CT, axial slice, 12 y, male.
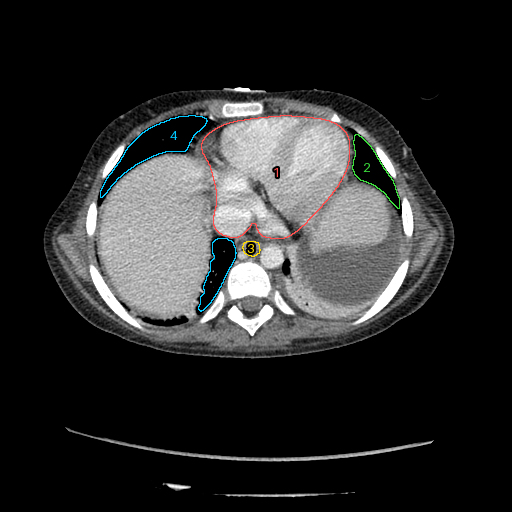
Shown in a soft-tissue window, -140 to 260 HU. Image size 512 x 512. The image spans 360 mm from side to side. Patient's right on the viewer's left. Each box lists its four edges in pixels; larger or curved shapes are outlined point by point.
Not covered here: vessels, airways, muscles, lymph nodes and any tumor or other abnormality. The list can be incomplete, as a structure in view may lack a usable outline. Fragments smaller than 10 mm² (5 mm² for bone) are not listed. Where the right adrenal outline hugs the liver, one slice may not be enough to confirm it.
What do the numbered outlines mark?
1: heart
2: left lung
3: esophagus
4: right lung
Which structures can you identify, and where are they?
Liver at outline (168, 153) (193, 156) (204, 167) (209, 194) (209, 251) (203, 278) (190, 309) (178, 314) (155, 315) (132, 305) (113, 285) (101, 257) (99, 225) (108, 196) (119, 180) (141, 164); outline (349, 182) (369, 184) (387, 197) (389, 228) (386, 237) (374, 246) (344, 246) (312, 255) (310, 240) (319, 218) (335, 195). Right lung: outline (188, 115) (202, 116) (207, 121) (193, 136) (185, 151) (166, 151) (136, 164) (119, 177) (107, 192) (100, 197) (100, 190) (106, 178) (127, 147) (142, 132) (170, 118); outline (217, 238) (227, 238) (233, 242) (236, 252) (235, 258) (217, 293) (211, 302) (203, 310) (200, 311) (198, 309) (200, 296) (204, 292) (203, 285) (210, 270) (210, 261) (214, 257) (212, 253) (212, 242). Heart: outline (280, 115) (321, 118) (339, 125) (349, 139) (346, 171) (322, 206) (291, 235) (265, 237) (254, 223) (238, 237) (222, 235) (213, 225) (216, 190) (210, 166) (202, 153) (202, 140) (209, 132) (229, 122). Spinal canal at outline (247, 296) (252, 296) (259, 300) (259, 306) (256, 310) (248, 311) (241, 306) (241, 300). The esophagus is at outline (246, 241) (258, 242) (260, 249) (259, 253) (254, 256) (244, 253) (242, 246) (243, 243). Left lung at outline (355, 134) (361, 136) (371, 146) (383, 167) (393, 180) (399, 197) (399, 208) (397, 208) (382, 191) (374, 185) (360, 180) (354, 174) (352, 165) (355, 155) (353, 144). The bones are at outline (91, 204) (95, 205) (96, 224) (93, 232) (89, 234) (86, 230) (86, 218); outline (91, 266) (93, 266) (97, 270) (113, 296) (126, 313) (139, 324) (139, 326) (135, 326) (123, 319) (106, 303) (93, 282) (90, 273); outline (121, 146) (123, 147) (123, 150) (119, 158) (107, 174) (104, 176) (102, 173) (105, 165) (114, 152); outline (220, 292) (223, 294) (224, 299) (221, 308) (213, 317) (206, 321) (202, 321) (205, 314) (216, 301); outline (243, 103) (258, 103) (261, 105) (261, 112) (238, 116) (224, 115) (222, 109) (225, 104); outline (250, 261) (257, 264) (263, 269) (268, 277) (270, 289) (265, 296) (248, 294) (242, 297) (236, 297) (232, 299) (228, 290) (228, 277) (230, 272) (238, 264); outline (265, 305) (268, 305) (272, 309) (272, 314) (256, 329) (252, 335) (245, 328) (228, 317) (228, 311) (233, 306) (235, 306) (241, 312) (242, 316) (245, 319) (252, 319) (258, 316) (261, 309); left=274, top=292, right=292, bottom=313; left=331, top=114, right=339, bottom=121; outline (405, 261) (408, 263) (405, 275) (400, 286) (391, 299) (372, 316) (363, 321) (357, 322) (377, 301) (398, 268); outline (377, 148) (379, 148) (391, 162) (395, 171) (394, 176) (387, 170) (381, 161) (376, 151); outline (404, 199) (407, 200) (409, 203) (412, 212) (413, 229) (410, 235) (408, 235) (405, 232) (402, 222) (402, 203). The skin surface is at outline (224, 88) (266, 92) (337, 92) (367, 104) (392, 124) (446, 209) (453, 227) (453, 246) (445, 270) (420, 307) (383, 331) (340, 347) (281, 357) (212, 357) (173, 353) (134, 343) (96, 327) (72, 306) (48, 265) (44, 232) (96, 138) (114, 119) (157, 96) (183, 90).